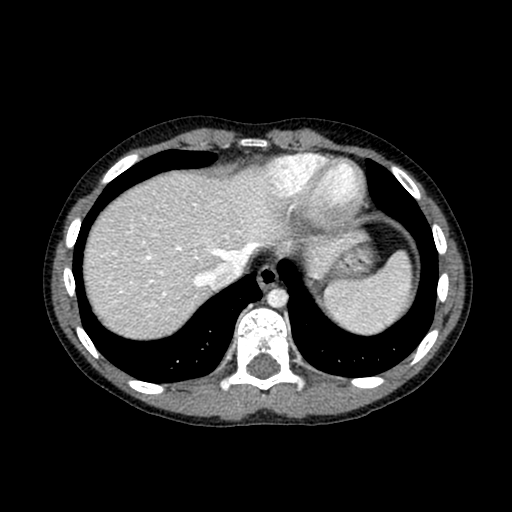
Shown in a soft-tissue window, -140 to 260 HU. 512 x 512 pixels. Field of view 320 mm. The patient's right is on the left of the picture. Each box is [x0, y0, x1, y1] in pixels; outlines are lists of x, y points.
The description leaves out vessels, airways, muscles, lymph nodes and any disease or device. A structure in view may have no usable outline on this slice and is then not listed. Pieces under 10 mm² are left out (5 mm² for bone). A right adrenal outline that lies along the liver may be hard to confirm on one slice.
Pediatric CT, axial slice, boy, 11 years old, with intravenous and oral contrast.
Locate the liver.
Outline 251,163 264,164 266,200 282,210 293,224 295,245 292,251 283,257 269,246 255,249 237,278 212,294 168,335 135,339 105,326 94,313 83,276 86,240 102,211 132,187 164,172 187,172 225,179; outline 356,228 362,228 368,238 343,251 330,264 323,276 313,278 306,274 303,264 303,249 306,238 317,235 338,235.
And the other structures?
Spinal canal: [249, 356, 278, 378]
Right lung: outline 168,150 206,152 213,158 197,167 158,171 119,192 97,212 81,251 83,294 96,321 103,329 124,340 157,342 175,336 209,300 248,275 255,280 261,295 239,311 229,342 210,371 171,381 147,381 113,363 85,329 74,277 74,250 82,224 104,189 133,166
Left lung: outline 369,160 384,168 401,185 429,227 437,254 435,301 429,326 403,358 369,375 342,375 313,365 296,344 288,310 289,288 278,268 281,262 288,263 320,313 347,334 359,338 379,336 408,314 420,288 422,256 410,230 372,197 368,185
Heart: outline 289,153 318,153 345,158 362,170 366,182 365,198 348,224 330,231 317,231 288,210 269,201 265,184 267,165 272,158
Esophagus: [257, 265, 277, 292]
Spleen: outline 401,249 404,249 409,257 411,282 400,314 383,330 371,335 347,329 330,313 324,302 324,294 329,283 337,279 367,279 375,274 394,252
Stomach: [328, 240, 379, 276]
Bones: [63, 268, 74, 295]; [66, 219, 80, 247]; [77, 328, 97, 357]; outline 134,154 137,157 127,168 109,181 103,181 107,172 115,164 123,158; [129, 380, 162, 394]; outline 260,308 275,312 285,322 288,366 290,371 302,382 299,388 296,381 278,382 266,389 250,383 231,383 226,389 222,387 222,382 238,370 237,329 240,321 246,314 with a hole 261,350 268,352 281,366 277,374 263,380 251,376 246,372 245,367; [242, 138, 266, 145]; [352, 377, 382, 388]; outline 393,167 401,170 415,184 419,191 418,198 412,195 399,181 392,170; outline 434,330 437,331 437,336 432,346 420,359 412,363 419,345 423,339; [432, 225, 446, 253]; [437, 274, 448, 301]
Skin surface: outline 195,115 241,122 310,117 350,124 392,144 434,182 465,240 473,288 467,319 456,343 437,369 416,389 371,413 338,423 206,427 142,411 102,388 77,366 50,323 43,296 44,257 58,215 77,182 115,146 155,124